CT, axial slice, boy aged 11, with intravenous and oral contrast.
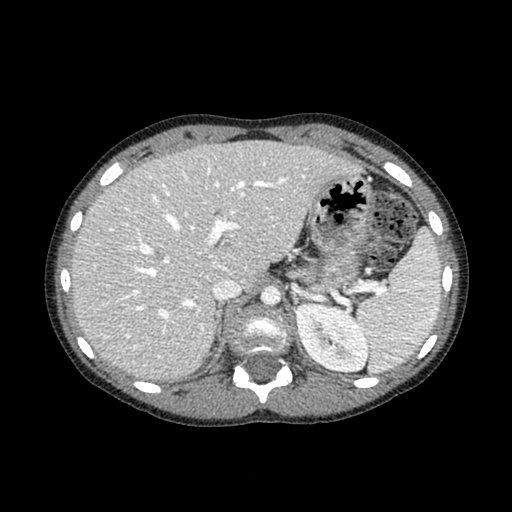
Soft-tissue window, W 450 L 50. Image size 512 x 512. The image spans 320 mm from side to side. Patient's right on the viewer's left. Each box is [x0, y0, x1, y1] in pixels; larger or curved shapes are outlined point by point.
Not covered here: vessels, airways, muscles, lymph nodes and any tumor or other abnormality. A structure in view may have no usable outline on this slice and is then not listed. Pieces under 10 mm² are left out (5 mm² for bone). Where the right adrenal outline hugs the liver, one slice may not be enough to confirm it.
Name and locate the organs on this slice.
Spinal canal: outline 262,354 272,355 277,362 277,369 272,378 258,381 251,376 247,367 247,363 250,358. The liver is at outline 248,140 312,147 357,164 364,171 337,177 322,188 310,201 287,254 269,263 262,276 244,293 214,303 212,341 204,358 192,371 172,378 147,378 109,364 87,339 74,307 73,257 88,211 114,182 153,160 199,146. Spleen at outline 422,226 431,235 439,265 439,299 435,319 423,343 407,361 387,371 369,373 370,345 356,309 368,298 389,288 390,273 407,254 418,228. Stomach at outline 348,176 359,176 372,186 372,214 365,252 358,271 346,283 334,289 316,292 312,286 320,277 321,262 320,254 309,236 312,210 329,185. Pancreas: outline 305,263 313,265 316,269 317,276 311,283 304,284 300,280 292,279 286,275 286,273 293,268. Large intestine at outline 377,189 392,189 405,197 415,208 418,223 409,245 387,272 365,278 363,270 372,228 375,190. The left adrenal gland is at [289, 291, 299, 304]. Left kidney: outline 304,303 335,308 355,319 363,332 367,346 367,358 361,369 330,369 310,355 304,346 297,324 298,306. Bones: [60, 270, 69, 289]; [70, 213, 81, 230]; [78, 338, 93, 357]; outline 114,164 119,165 121,168 121,173 109,183 103,185 100,182 102,175; [135, 382, 159, 393]; outline 238,366 247,373 249,380 251,382 258,385 264,385 272,381 284,366 286,366 289,369 291,373 291,380 285,385 276,386 272,388 268,392 265,400 261,401 253,390 245,387 239,387 235,383 234,372 236,367; outline 262,318 272,321 280,330 281,333 269,335 263,332 251,333 247,330 247,325 252,320; [255, 346, 268, 350]; [355, 378, 377, 387]; outline 389,162 401,168 408,175 411,181 409,185 404,184 386,170 385,165; [419, 336, 435, 357]; [428, 212, 442, 234]; [442, 267, 451, 290]. Skin surface at outline 305,112 349,118 384,135 425,171 449,203 465,244 469,284 459,329 439,364 416,386 373,409 338,421 311,424 181,425 136,409 91,383 61,345 50,321 44,294 44,271 52,233 66,200 78,183 117,143 167,118 186,114 272,118.